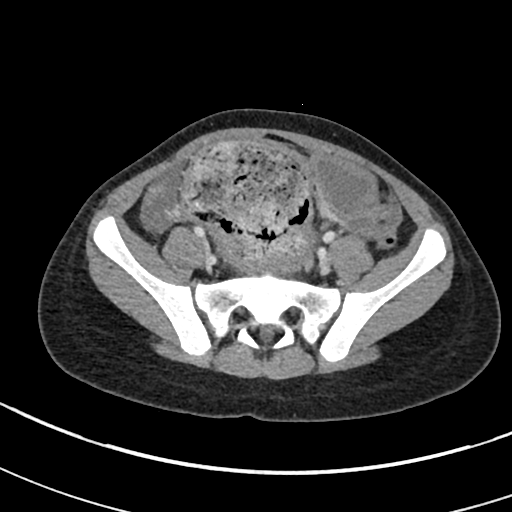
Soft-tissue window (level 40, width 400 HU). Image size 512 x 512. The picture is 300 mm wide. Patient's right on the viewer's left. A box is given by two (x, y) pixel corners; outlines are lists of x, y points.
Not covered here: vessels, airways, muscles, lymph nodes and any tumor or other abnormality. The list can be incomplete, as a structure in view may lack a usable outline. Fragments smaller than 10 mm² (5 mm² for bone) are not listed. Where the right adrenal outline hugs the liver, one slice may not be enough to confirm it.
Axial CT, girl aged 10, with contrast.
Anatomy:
Large bowel: outline (221, 138) (264, 142) (295, 154) (308, 171) (309, 182) (303, 195) (284, 215) (272, 221) (251, 221) (208, 205) (194, 205) (185, 211) (182, 221) (161, 233) (146, 230) (139, 220) (139, 210) (149, 183) (194, 151); outline (382, 189) (388, 191) (397, 199) (402, 213) (402, 223) (395, 232) (396, 245) (393, 248) (386, 250) (376, 249) (374, 247) (374, 241) (364, 239) (353, 232) (349, 226) (350, 220) (367, 215) (379, 205). Bladder at outline (316, 153) (341, 157) (370, 171) (377, 180) (377, 204) (366, 213) (357, 216) (345, 216) (333, 210) (326, 202) (314, 173) (311, 156). Rectum: outline (307, 195) (311, 197) (314, 211) (315, 255) (306, 267) (292, 273) (243, 274) (232, 271) (214, 254) (209, 233) (188, 216) (189, 210) (205, 207) (245, 223) (271, 224) (291, 213). The bone is at outline (110, 216) (114, 219) (128, 251) (147, 272) (166, 283) (189, 288) (193, 307) (210, 344) (202, 354) (190, 354) (184, 350) (172, 323) (155, 298) (96, 244) (93, 237) (95, 229) (101, 220); outline (266, 275) (338, 291) (339, 305) (327, 320) (317, 326) (318, 335) (313, 342) (302, 332) (305, 315) (297, 305) (290, 305) (279, 315) (280, 324) (258, 322) (244, 305) (237, 305) (230, 311) (227, 329) (222, 335) (216, 333) (208, 314) (198, 306) (195, 298) (198, 284) (210, 285); (238, 328)-(257, 347); (274, 326)-(293, 348); outline (428, 229) (437, 232) (442, 238) (445, 248) (443, 258) (385, 301) (360, 328) (347, 353) (341, 359) (327, 360) (320, 352) (320, 348) (341, 313) (346, 294) (375, 291) (396, 278) (413, 259). Body surface (skin) at outline (239, 108) (298, 112) (341, 124) (388, 153) (450, 208) (491, 278) (501, 317) (497, 347) (486, 366) (469, 383) (434, 401) (390, 415) (355, 421) (289, 425) (247, 418) (199, 419) (148, 409) (93, 389) (70, 376) (53, 360) (38, 326) (40, 285) (54, 250) (85, 201) (105, 181) (182, 128) (211, 114).